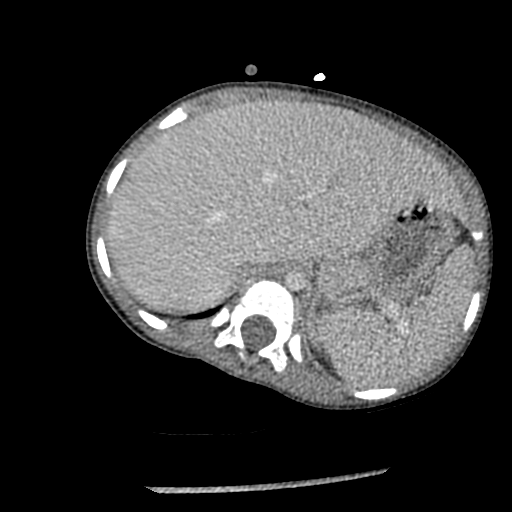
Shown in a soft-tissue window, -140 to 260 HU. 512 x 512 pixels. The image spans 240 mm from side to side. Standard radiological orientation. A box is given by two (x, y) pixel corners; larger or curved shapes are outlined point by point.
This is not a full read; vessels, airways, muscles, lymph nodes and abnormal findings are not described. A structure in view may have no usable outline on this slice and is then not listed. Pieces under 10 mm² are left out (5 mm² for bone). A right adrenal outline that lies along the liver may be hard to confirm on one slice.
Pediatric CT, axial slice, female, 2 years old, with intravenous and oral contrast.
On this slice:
Spinal canal at outline (252, 316) (262, 316) (267, 318) (275, 328) (275, 335) (273, 340) (264, 347) (259, 349) (248, 348) (242, 338) (242, 324) (247, 318). Liver: outline (262, 101) (345, 108) (370, 116) (409, 136) (434, 153) (455, 177) (467, 205) (464, 219) (439, 201) (413, 197) (396, 207) (373, 237) (360, 247) (245, 263) (220, 300) (198, 309) (170, 312) (145, 303) (125, 285) (109, 245) (110, 219) (126, 176) (154, 141) (182, 122) (220, 108); 103.5 cm². The spleen is at outline (464, 243) (472, 246) (475, 255) (473, 286) (461, 321) (436, 361) (415, 375) (391, 383) (359, 385) (342, 377) (322, 348) (319, 336) (321, 320) (332, 312) (350, 308) (387, 317) (407, 312) (429, 294) (452, 251); 23.7 cm². Bones at (97, 238)-(110, 275); (107, 160)-(126, 193); (139, 310)-(166, 329); (159, 108)-(186, 128); outline (263, 280) (275, 282) (283, 287) (289, 293) (293, 303) (291, 333) (282, 345) (287, 358) (285, 366) (280, 371) (276, 370) (268, 357) (259, 354) (260, 350) (269, 345) (276, 335) (274, 323) (266, 315) (254, 313) (243, 320) (240, 326) (243, 342) (241, 348) (232, 343) (219, 347) (215, 344) (218, 335) (230, 325) (231, 321) (228, 318) (220, 325) (214, 326) (212, 324) (214, 318) (224, 308) (230, 315) (241, 303) (241, 299) (248, 289) (254, 283); (288, 335)-(301, 360); (355, 388)-(395, 399); (464, 294)-(479, 328); (473, 233)-(481, 239). Skin surface: outline (261, 77) (318, 86) (399, 114) (447, 144) (477, 178) (487, 202) (493, 236) (487, 301) (463, 355) (443, 378) (427, 389) (368, 409) (334, 410) (306, 405) (201, 361) (152, 345) (118, 317) (99, 291) (87, 260) (86, 225) (96, 186) (117, 150) (149, 118) (182, 96) (232, 79) (258, 81).